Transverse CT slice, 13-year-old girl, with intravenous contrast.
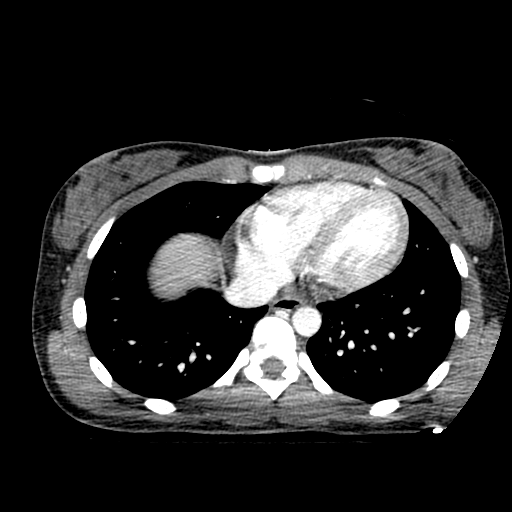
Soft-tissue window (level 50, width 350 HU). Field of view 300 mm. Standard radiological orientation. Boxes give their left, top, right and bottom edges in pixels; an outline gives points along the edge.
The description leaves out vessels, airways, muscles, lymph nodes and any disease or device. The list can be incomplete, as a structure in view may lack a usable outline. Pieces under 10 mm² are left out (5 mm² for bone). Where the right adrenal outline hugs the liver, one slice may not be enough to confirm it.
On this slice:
Right breast: outline (158, 148) (183, 149) (189, 155) (173, 171) (110, 203) (74, 251) (64, 251) (55, 245) (54, 215) (71, 178) (81, 167) (111, 152) (131, 154); area 20.9 cm²
Right lung: outline (186, 182) (232, 186) (253, 184) (264, 191) (245, 206) (221, 233) (181, 229) (159, 241) (143, 267) (141, 280) (146, 296) (156, 305) (171, 306) (196, 292) (208, 291) (234, 308) (252, 310) (264, 307) (265, 311) (251, 324) (249, 339) (231, 364) (214, 381) (179, 397) (154, 397) (138, 393) (117, 381) (96, 354) (88, 335) (86, 286) (92, 264) (112, 227) (133, 208) with a hole (120, 337) (133, 338) (138, 342) (129, 346) with a hole (190, 347) (196, 349) (199, 359) (184, 377) (177, 374) (175, 365) (187, 359); area 73.8 cm²
Liver: outline (182, 235) (196, 235) (214, 245) (220, 256) (218, 270) (211, 282) (197, 284) (176, 297) (157, 297) (152, 291) (149, 278) (153, 260) (168, 241); area 11.5 cm²
Heart: outline (322, 181) (344, 181) (378, 188) (400, 200) (407, 219) (407, 237) (397, 265) (384, 276) (349, 293) (318, 282) (313, 273) (299, 271) (292, 282) (285, 283) (262, 305) (241, 307) (226, 300) (224, 294) (235, 274) (237, 250) (232, 235) (243, 212) (277, 188); area 57.3 cm²
Vertebral canal: outline (272, 355) (279, 357) (285, 364) (285, 367) (275, 380) (265, 378) (263, 376) (263, 371) (260, 367) (260, 361)
Esophagus: outline (280, 298) (296, 299) (300, 301) (301, 304) (289, 312) (282, 308) (272, 307) (273, 302); area 1.0 cm²
Left lung: outline (407, 202) (437, 231) (447, 245) (457, 271) (459, 304) (453, 320) (453, 335) (443, 358) (422, 383) (399, 395) (363, 399) (334, 388) (318, 372) (308, 354) (308, 342) (319, 332) (325, 319) (330, 329) (334, 327) (320, 305) (337, 303) (375, 284) (392, 274) (402, 263) (410, 240) with a hole (407, 305) (412, 311) (402, 316) (401, 311) with a hole (406, 325) (420, 325) (422, 329) (410, 339) (405, 335) with a hole (389, 330) (396, 334) (393, 342) (387, 337) with a hole (350, 338) (356, 347) (349, 352) (345, 343) with a hole (338, 347) (346, 351) (340, 358) (335, 354); area 54.0 cm²
Left breast: outline (417, 142) (439, 144) (455, 154) (464, 180) (492, 211) (493, 233) (488, 247) (479, 248) (470, 244) (428, 193) (388, 173) (371, 153) (372, 147) (378, 145) (411, 146); area 19.5 cm²
Bone: outline (78, 298) (81, 298) (83, 300) (86, 314) (85, 323) (80, 327) (78, 327) (74, 323) (72, 313) (74, 302); outline (111, 219) (113, 220) (111, 225) (96, 252) (92, 257) (88, 257) (87, 251) (94, 236) (101, 227); outline (92, 357) (96, 358) (110, 375) (110, 386) (105, 385) (92, 371) (89, 361); outline (149, 399) (165, 400) (169, 402) (174, 407) (174, 409) (168, 413) (163, 414) (155, 412) (145, 404) (145, 402); outline (265, 317) (281, 318) (288, 323) (295, 338) (296, 354) (303, 352) (308, 357) (315, 371) (330, 388) (330, 393) (322, 393) (315, 388) (309, 375) (299, 365) (297, 367) (300, 372) (297, 379) (274, 399) (247, 378) (244, 369) (249, 365) (248, 362) (236, 372) (230, 384) (214, 385) (244, 349) (247, 349) (250, 354) (256, 349) (253, 341) (254, 330) (259, 321) with a hole (271, 355) (281, 359) (286, 366) (282, 372) (284, 380) (268, 380) (261, 377) (262, 371) (259, 364); outline (257, 166) (283, 166) (284, 171) (283, 174) (276, 179) (272, 178) (267, 181) (261, 182) (258, 181) (252, 173) (253, 169); outline (392, 399) (396, 400) (398, 403) (398, 406) (393, 411) (382, 416) (376, 416) (370, 413) (372, 406) (376, 403) (383, 400); outline (444, 362) (448, 363) (447, 373) (437, 385) (431, 389) (427, 389) (428, 380) (430, 376); outline (452, 244) (454, 244) (460, 250) (465, 259) (467, 266) (466, 276) (463, 276) (456, 266) (450, 247); outline (462, 310) (467, 311) (469, 315) (469, 325) (466, 333) (462, 337) (460, 337) (456, 333) (455, 323) (458, 314)
Body surface (skin): outline (379, 136) (424, 138) (447, 146) (485, 185) (501, 217) (510, 275) (505, 314) (482, 375) (463, 406) (445, 426) (410, 431) (323, 428) (217, 433) (212, 429) (195, 431) (186, 428) (143, 432) (81, 423) (52, 400) (42, 381) (32, 346) (32, 296) (46, 213) (59, 188) (75, 170) (109, 150) (158, 140) (200, 142) (247, 151) (277, 151)